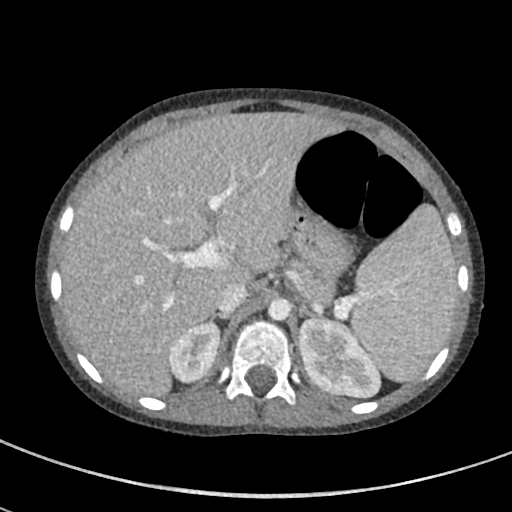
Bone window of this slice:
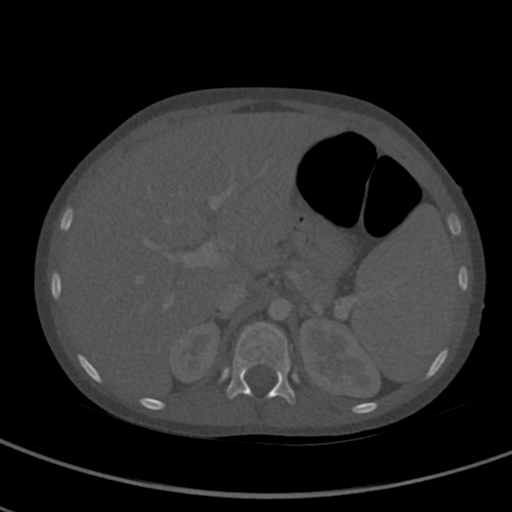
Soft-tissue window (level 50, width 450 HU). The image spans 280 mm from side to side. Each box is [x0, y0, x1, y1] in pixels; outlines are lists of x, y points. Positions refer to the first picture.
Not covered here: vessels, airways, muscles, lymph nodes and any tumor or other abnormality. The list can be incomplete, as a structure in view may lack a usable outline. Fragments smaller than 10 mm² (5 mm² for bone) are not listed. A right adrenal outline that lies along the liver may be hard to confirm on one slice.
Axial CT, 6 y, male, with contrast.
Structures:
Liver: outline 278,112 315,116 341,126 311,139 295,158 287,208 287,234 278,243 283,255 281,264 254,279 246,298 233,313 217,313 190,325 172,341 167,352 170,388 165,394 142,394 115,385 101,373 79,343 65,306 64,252 82,200 125,156 168,132 223,116
Right kidney: outline 204,323 213,323 219,329 219,342 216,355 213,363 203,376 195,381 186,383 172,372 169,364 169,351 174,341 182,333 189,328
Spinal canal: outline 257,365 266,366 270,368 275,374 276,380 273,386 267,391 260,392 255,390 251,387 246,379 247,373
Stomach: outline 294,204 301,206 322,223 343,235 353,246 355,257 336,281 321,275 290,250 288,231
Pancreas: outline 292,257 299,258 310,266 320,276 333,284 335,288 335,298 330,305 325,306 319,303 312,296 301,277 288,264 288,261
Large intestine: outline 346,128 367,137 374,144 378,156 388,154 394,158 423,189 422,199 407,218 380,239 370,237 361,220 351,231 326,221 304,202 294,185 294,167 301,151 314,139
Left kidney: outline 308,318 335,321 351,332 381,378 379,390 374,395 353,397 331,392 310,378 304,365 299,341 302,324
Spleen: outline 421,204 432,205 440,217 455,266 456,297 451,326 441,347 419,375 401,382 389,379 381,372 352,331 350,323 358,267
Skeleton: [51, 272, 61, 299]; [60, 208, 73, 230]; [78, 354, 101, 382]; [139, 397, 164, 409]; outline 257,322 273,325 283,334 286,340 290,363 285,378 294,394 294,397 290,397 293,403 288,402 280,395 270,398 266,396 277,383 278,378 276,370 263,360 259,360 250,366 244,374 243,378 251,391 251,395 238,393 230,398 226,392 233,377 234,355 240,335 246,327; [352, 402, 377, 413]; [426, 349, 447, 378]; [448, 214, 460, 235]; [458, 266, 467, 290]
Outer skin contour: outline 216,88 317,90 373,104 407,126 433,153 460,189 475,220 483,253 485,285 481,318 473,345 456,374 418,410 391,423 345,435 292,437 254,433 194,437 144,427 111,414 86,396 60,365 40,321 34,281 38,241 55,196 82,160 127,119 166,98